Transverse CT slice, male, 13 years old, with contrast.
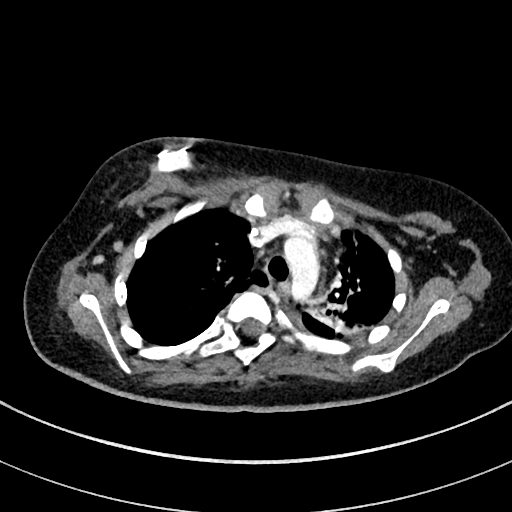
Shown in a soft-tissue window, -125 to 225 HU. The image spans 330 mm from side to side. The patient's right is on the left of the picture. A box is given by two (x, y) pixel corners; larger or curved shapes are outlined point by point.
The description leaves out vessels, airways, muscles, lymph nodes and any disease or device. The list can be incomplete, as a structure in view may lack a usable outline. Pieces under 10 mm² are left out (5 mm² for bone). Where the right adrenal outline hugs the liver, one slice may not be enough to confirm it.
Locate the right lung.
Outline (207, 210) (224, 210) (247, 223) (245, 237) (252, 257) (249, 274) (258, 272) (261, 280) (257, 283) (249, 275) (247, 286) (235, 291) (213, 320) (193, 337) (172, 345) (149, 341) (138, 331) (128, 310) (130, 275) (148, 244) (160, 233) with a hole (217, 257) (226, 261) (220, 272) (214, 270) with a hole (232, 274) (235, 277) (233, 281) (224, 287) (222, 282).
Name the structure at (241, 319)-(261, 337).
Spinal canal.
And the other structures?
- Left lung: outline (303, 312) (306, 312) (319, 322) (332, 329) (334, 334) (333, 336) (325, 337) (310, 331) (302, 321); outline (346, 230) (357, 231) (373, 240) (384, 252) (393, 273) (394, 294) (391, 305) (379, 321) (370, 325) (348, 325) (341, 316) (347, 309) (347, 304) (338, 299) (340, 296) (338, 290) (342, 284) (339, 268) (343, 251) (341, 235)
- Esophagus: (249, 268)-(272, 291)
- Bones: outline (83, 294) (91, 294) (96, 298) (103, 323) (113, 341) (117, 352) (127, 366) (129, 370) (128, 372) (120, 365) (108, 342) (106, 334) (97, 316) (91, 309) (87, 308) (80, 302) (80, 297); (114, 275)-(126, 305); outline (125, 324) (139, 335) (141, 339) (139, 347) (134, 347) (130, 345) (123, 337) (121, 333) (121, 328); (134, 236)-(145, 257); outline (216, 317) (222, 318) (225, 323) (231, 326) (232, 331) (239, 341) (236, 347) (206, 355) (201, 353) (201, 350) (204, 346) (218, 340) (224, 335) (225, 331) (222, 324) (219, 326) (219, 330) (216, 335) (200, 342) (189, 353) (186, 353) (184, 350) (169, 357) (160, 359) (152, 359) (140, 354) (140, 351) (143, 349) (157, 346) (167, 347) (183, 344) (206, 330) (213, 323); (174, 202)-(203, 220); (228, 292)-(270, 323); outline (263, 334) (268, 334) (272, 336) (274, 340) (254, 356) (247, 364) (245, 364) (243, 360) (236, 354) (236, 351) (257, 347) (260, 343) (259, 338); (245, 194)-(265, 216); (277, 310)-(291, 326); outline (297, 333) (326, 340) (335, 340) (347, 345) (349, 349) (343, 353) (330, 353) (318, 350) (315, 347) (309, 348) (301, 339) (296, 336); (311, 200)-(333, 223); outline (439, 299) (444, 299) (449, 303) (449, 307) (447, 310) (445, 312) (436, 314) (429, 320) (425, 326) (418, 332) (417, 335) (399, 353) (395, 359) (393, 367) (390, 370) (384, 371) (376, 365) (366, 365) (354, 370) (353, 366) (359, 360) (367, 356) (388, 354) (406, 342) (410, 336) (420, 327) (430, 308); (369, 325)-(388, 343); (388, 250)-(401, 271); (393, 293)-(405, 311)
- Skin surface: outline (162, 136) (214, 138) (401, 170) (434, 178) (461, 190) (510, 234) (510, 334) (448, 375) (417, 389) (369, 403) (314, 411) (220, 413) (174, 409) (111, 395) (62, 375) (39, 357) (28, 337) (23, 302) (30, 268) (47, 238) (96, 171) (120, 150)